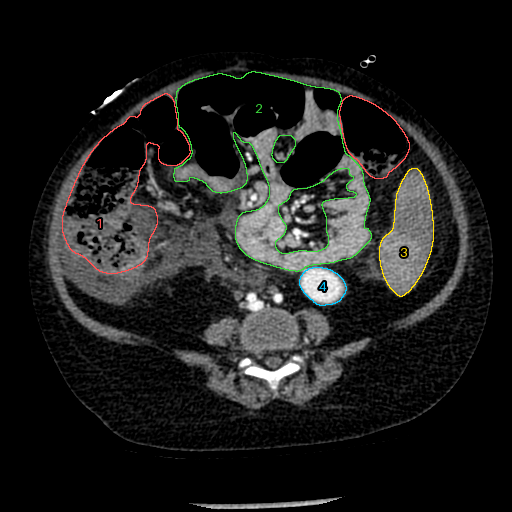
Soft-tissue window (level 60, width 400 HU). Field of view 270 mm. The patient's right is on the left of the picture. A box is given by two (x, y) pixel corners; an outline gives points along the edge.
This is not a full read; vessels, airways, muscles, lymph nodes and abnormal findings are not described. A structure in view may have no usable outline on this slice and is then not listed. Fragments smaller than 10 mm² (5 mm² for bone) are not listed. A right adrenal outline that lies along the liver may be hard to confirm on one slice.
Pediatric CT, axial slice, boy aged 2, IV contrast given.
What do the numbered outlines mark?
1: large intestine
2: small intestine
3: spleen
4: left kidney
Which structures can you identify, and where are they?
| Organ or tissue | Where |
|---|---|
| Spleen | outline (411, 168) (420, 171) (427, 186) (432, 210) (433, 241) (421, 275) (408, 292) (399, 296) (389, 287) (383, 276) (379, 246) (382, 238) (393, 227) (396, 193) (405, 174) |
| Small intestine | outline (251, 71) (339, 92) (341, 101) (337, 120) (344, 150) (361, 168) (370, 198) (364, 227) (370, 231) (371, 238) (352, 257) (313, 264) (295, 271) (255, 260) (239, 248) (235, 239) (237, 218) (242, 212) (261, 207) (269, 196) (269, 186) (252, 146) (241, 141) (234, 132) (233, 138) (247, 173) (242, 187) (220, 193) (193, 177) (187, 181) (174, 180) (174, 168) (188, 159) (192, 152) (187, 135) (178, 125) (175, 100) (178, 88) (194, 79) (217, 73) (240, 78) with a hole (280, 135) (290, 135) (295, 140) (283, 162) (277, 162) (271, 154) with a hole (341, 168) (349, 170) (353, 178) (346, 188) (356, 194) (322, 202) (327, 245) (317, 251) (280, 252) (275, 242) (284, 234) (286, 225) (278, 206) (289, 198) (294, 189) (313, 186) |
| Large intestine | outline (164, 93) (174, 101) (177, 128) (185, 136) (190, 153) (181, 163) (166, 165) (158, 159) (159, 147) (149, 142) (146, 145) (146, 159) (130, 201) (153, 207) (157, 215) (147, 256) (141, 264) (125, 271) (99, 271) (66, 243) (62, 232) (66, 202) (82, 165) (98, 142) (129, 116) (136, 117) (145, 103); outline (349, 95) (367, 100) (381, 108) (396, 121) (407, 137) (409, 149) (405, 158) (386, 177) (370, 176) (346, 148) (339, 110) (342, 100) |
| Left kidney | (299, 267)-(346, 305) |
| Bones | (241, 360)-(249, 365); outline (289, 363) (296, 364) (299, 367) (298, 369) (281, 377) (274, 384) (275, 387) (272, 387) (272, 384) (265, 378) (258, 377) (245, 372) (251, 366) (255, 366) (270, 372) (274, 372); (293, 356)-(301, 361) |
| Skin surface | outline (223, 51) (319, 58) (364, 71) (418, 111) (452, 147) (473, 179) (483, 202) (492, 244) (492, 288) (487, 318) (477, 346) (457, 382) (436, 404) (411, 421) (365, 437) (314, 446) (210, 453) (160, 450) (128, 442) (113, 433) (79, 401) (58, 370) (36, 318) (28, 277) (32, 221) (52, 170) (101, 104) (168, 62) |